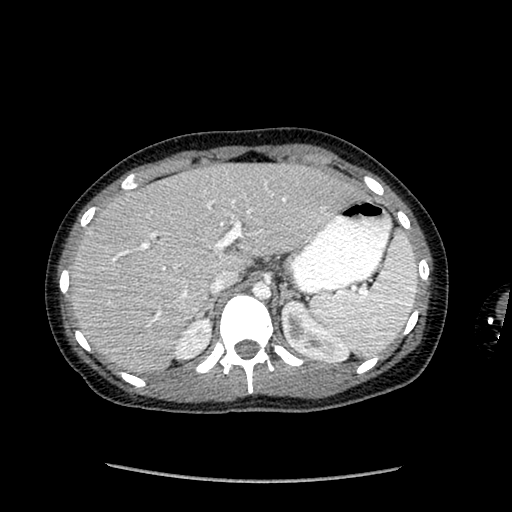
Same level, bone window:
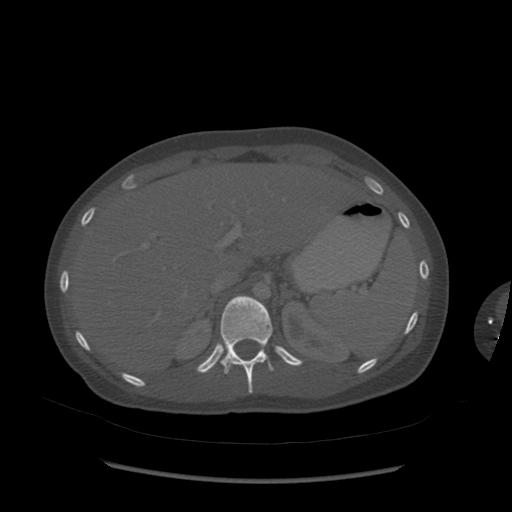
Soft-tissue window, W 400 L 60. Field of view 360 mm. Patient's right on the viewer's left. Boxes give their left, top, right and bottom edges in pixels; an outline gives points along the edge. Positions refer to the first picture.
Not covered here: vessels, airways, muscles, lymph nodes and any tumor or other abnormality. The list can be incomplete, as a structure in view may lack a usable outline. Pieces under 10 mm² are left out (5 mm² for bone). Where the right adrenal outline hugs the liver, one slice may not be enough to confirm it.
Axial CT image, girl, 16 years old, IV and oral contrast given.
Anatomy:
- Vertebral canal: left=235, top=340, right=259, bottom=359
- Liver: outline (236, 163) (310, 166) (346, 182) (369, 197) (337, 210) (291, 251) (255, 257) (243, 271) (224, 269) (215, 273) (208, 283) (205, 301) (177, 337) (166, 368) (140, 373) (112, 364) (87, 339) (74, 312) (71, 297) (74, 262) (92, 223) (110, 204) (156, 180) (205, 166); area 162.7 cm²
- Spleen: outline (397, 226) (406, 235) (413, 252) (417, 278) (413, 304) (394, 339) (375, 355) (362, 358) (314, 317) (310, 300) (321, 294) (368, 290) (384, 264); area 33.1 cm²
- Stomach: outline (366, 201) (383, 206) (392, 222) (389, 240) (377, 269) (365, 280) (347, 287) (318, 293) (295, 290) (284, 274) (283, 264) (287, 258) (343, 209); area 32.5 cm²
- Right adrenal: outline (212, 296) (216, 296) (213, 306) (214, 317) (212, 319) (210, 318) (207, 310) (203, 314) (199, 315) (200, 311); area 1.0 cm²
- Left adrenal: left=279, top=286, right=299, bottom=306
- Right kidney: left=174, top=318, right=211, bottom=361; area 5.5 cm²
- Left kidney: outline (292, 300) (302, 304) (319, 324) (348, 347) (349, 353) (345, 359) (339, 362) (319, 361) (302, 355) (289, 344) (282, 326) (282, 310) (284, 305); area 12.1 cm²
- Bone: left=59, top=270, right=70, bottom=292; left=75, top=331, right=90, bottom=350; left=80, top=207, right=95, bottom=226; outline (121, 372) (134, 375) (142, 379) (145, 384) (143, 386) (137, 387) (126, 381) (122, 377) (120, 373); left=122, top=174, right=137, bottom=190; outline (239, 296) (249, 296) (263, 304) (268, 311) (273, 328) (263, 350) (274, 368) (272, 371) (268, 369) (266, 359) (262, 363) (258, 362) (254, 365) (251, 393) (248, 392) (245, 371) (240, 365) (233, 364) (228, 373) (224, 373) (224, 367) (218, 360) (205, 373) (196, 370) (198, 365) (212, 352) (215, 344) (221, 340) (219, 326) (223, 309) (230, 301) with a hole (243, 339) (254, 340) (261, 346) (258, 352) (248, 360) (242, 359) (234, 349) (234, 345); outline (277, 345) (282, 346) (292, 355) (302, 360) (303, 361) (301, 364) (298, 366) (289, 367) (275, 351) (275, 346); left=357, top=356, right=378, bottom=374; outline (366, 176) (372, 178) (381, 185) (383, 188) (383, 193) (381, 195) (377, 194) (367, 186) (364, 180); left=397, top=211, right=409, bottom=228; left=403, top=310, right=418, bottom=334; left=417, top=259, right=429, bottom=279
- Body surface (skin): outline (281, 127) (326, 132) (360, 148) (392, 173) (431, 218) (445, 251) (448, 287) (443, 328) (425, 368) (411, 382) (388, 393) (342, 407) (303, 413) (278, 410) (175, 413) (120, 405) (97, 394) (61, 353) (46, 312) (44, 284) (48, 258) (58, 228) (69, 209) (114, 165) (162, 140) (195, 132); left=475, top=289, right=509, bottom=351